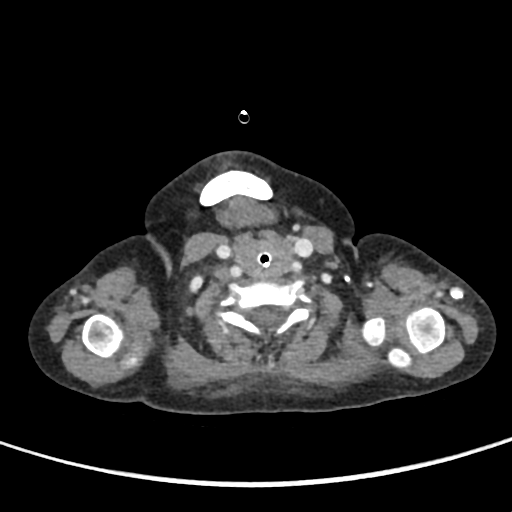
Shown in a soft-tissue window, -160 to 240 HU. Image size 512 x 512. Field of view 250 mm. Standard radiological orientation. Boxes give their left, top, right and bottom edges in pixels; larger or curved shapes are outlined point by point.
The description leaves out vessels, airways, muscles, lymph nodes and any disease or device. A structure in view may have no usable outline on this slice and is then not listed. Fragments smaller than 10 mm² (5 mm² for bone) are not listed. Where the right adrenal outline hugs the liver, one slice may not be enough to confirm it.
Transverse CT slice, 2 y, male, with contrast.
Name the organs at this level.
Spinal canal and esophagus.
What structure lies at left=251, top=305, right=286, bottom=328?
Spinal canal.
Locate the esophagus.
At left=261, top=262, right=280, bottom=278.
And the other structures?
- Bones: left=82, top=314, right=122, bottom=356; left=200, top=171, right=272, bottom=205; left=220, top=312, right=258, bottom=332; left=231, top=281, right=302, bottom=307; left=278, top=308, right=308, bottom=332; left=298, top=294, right=309, bottom=301; left=363, top=318, right=384, bottom=345; left=389, top=349, right=409, bottom=365; left=406, top=308, right=444, bottom=352
- Skin surface: outline (228, 150) (260, 154) (328, 188) (353, 219) (354, 241) (369, 234) (395, 236) (422, 250) (464, 280) (483, 299) (495, 324) (495, 341) (485, 364) (468, 379) (439, 391) (325, 413) (182, 415) (159, 411) (144, 404) (103, 401) (53, 381) (36, 362) (28, 342) (32, 317) (42, 301) (99, 252) (119, 240) (142, 234) (150, 201) (171, 179) (199, 160)